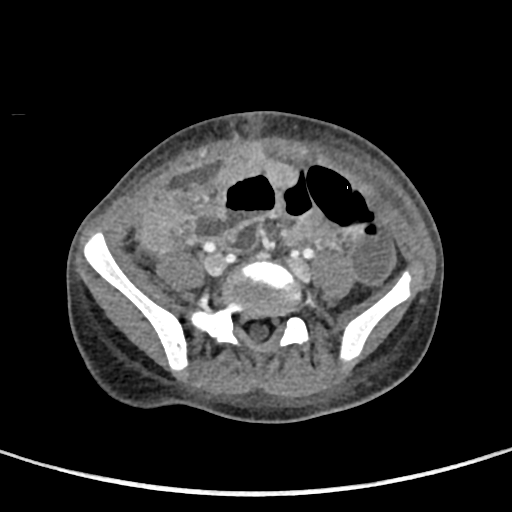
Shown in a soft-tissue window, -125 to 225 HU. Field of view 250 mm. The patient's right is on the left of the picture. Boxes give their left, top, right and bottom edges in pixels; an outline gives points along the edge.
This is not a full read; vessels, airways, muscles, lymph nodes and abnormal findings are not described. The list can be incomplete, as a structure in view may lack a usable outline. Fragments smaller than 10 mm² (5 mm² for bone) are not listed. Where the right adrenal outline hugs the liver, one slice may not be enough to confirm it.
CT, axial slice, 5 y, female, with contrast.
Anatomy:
| Structure | Location |
|---|---|
| Small bowel | outline (241, 149) (266, 149) (293, 156) (294, 182) (280, 192) (285, 214) (289, 218) (300, 218) (316, 209) (331, 226) (351, 235) (351, 247) (344, 248) (322, 237) (317, 237) (306, 247) (289, 247) (285, 244) (288, 230) (274, 214) (244, 226) (234, 242) (226, 247) (207, 239) (191, 240) (176, 247) (162, 244) (152, 250) (139, 245) (136, 239) (138, 219) (157, 183) (189, 166); area 30.5 cm² |
| Large bowel | left=157, top=246, right=170, bottom=256; outline (295, 159) (339, 171) (373, 205) (396, 250) (395, 263) (381, 285) (365, 285) (357, 279) (352, 267) (354, 237) (350, 232) (335, 227) (315, 207) (295, 217) (286, 213) (282, 192) (296, 182) (298, 171) (292, 163); area 15.7 cm² |
| Bone | outline (98, 233) (103, 236) (110, 255) (127, 279) (148, 299) (169, 312) (179, 323) (185, 342) (186, 365) (182, 368) (174, 369) (170, 365) (158, 333) (142, 311) (88, 261) (84, 248) (92, 237); outline (230, 305) (235, 305) (239, 308) (230, 313) (232, 322) (231, 332) (236, 340) (236, 343) (218, 341) (216, 337) (210, 335) (206, 330) (197, 326) (192, 320) (193, 315) (197, 312) (214, 314) (219, 311) (225, 310); outline (256, 262) (267, 262) (280, 266) (290, 275) (290, 281) (283, 287) (276, 287) (263, 280) (255, 280) (249, 275) (246, 275) (243, 269) (250, 264); outline (293, 317) (299, 318) (304, 323) (307, 332) (307, 339) (301, 343) (293, 342) (281, 345) (280, 341) (287, 327) (287, 322) (290, 318); outline (405, 272) (407, 272) (410, 277) (409, 295) (387, 311) (376, 322) (356, 356) (350, 359) (343, 358) (341, 356) (343, 337) (345, 329) (349, 323) (385, 296) (395, 286) |
| Body surface (skin) | outline (257, 110) (300, 114) (347, 128) (387, 154) (415, 186) (435, 222) (443, 252) (441, 301) (429, 346) (414, 370) (387, 392) (361, 405) (302, 421) (253, 423) (190, 407) (140, 408) (122, 403) (106, 393) (92, 378) (72, 336) (67, 311) (66, 266) (74, 235) (88, 213) (120, 178) (161, 141) (202, 120) |